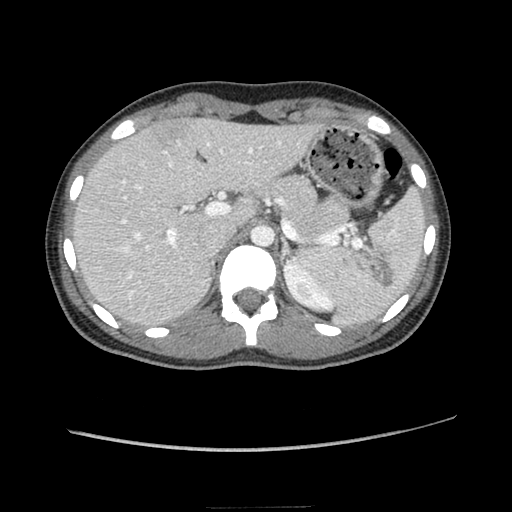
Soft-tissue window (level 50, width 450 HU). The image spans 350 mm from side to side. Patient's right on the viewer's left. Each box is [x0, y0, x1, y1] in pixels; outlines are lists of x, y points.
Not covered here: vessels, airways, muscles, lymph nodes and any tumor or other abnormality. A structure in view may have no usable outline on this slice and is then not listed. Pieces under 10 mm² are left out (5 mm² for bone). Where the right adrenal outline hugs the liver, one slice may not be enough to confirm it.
Pediatric CT, axial slice, 15-year-old girl, contrast-enhanced.
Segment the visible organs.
[{"structure": "liver", "location": ["outline 184,118 248,125 319,123 323,126 293,165 250,192 258,201 257,209 210,257 210,279 201,299 167,321 136,323 107,309 89,289 74,244 76,208 92,168 110,148 153,124"]},
{"structure": "right adrenal gland", "location": ["[211, 256, 215, 279]"]},
{"structure": "spinal canal", "location": ["[237, 287, 260, 308]"]},
{"structure": "pancreas", "location": ["outline 289,175 302,176 308,180 313,186 317,198 321,201 330,197 338,199 348,209 348,218 334,230 322,233 316,242 308,242 300,237 285,215 285,202 278,197 262,195 257,190 263,184"]},
{"structure": "left adrenal gland", "location": ["[280, 235, 290, 265]"]},
{"structure": "left kidney", "location": ["outline 290,257 296,258 331,296 333,300 333,307 330,311 318,311 311,309 300,303 290,293 286,284 284,273 285,263"]},
{"structure": "spleen", "location": ["outline 412,186 419,194 423,223 417,265 410,280 393,302 376,316 360,322 332,321 335,308 332,295 301,262 295,250 305,246 331,246 369,251 373,247 369,229"]},
{"structure": "stomach", "location": ["outline 331,125 349,126 360,131 374,143 381,155 381,186 373,203 365,209 355,209 342,201 319,183 308,168 307,152 311,142 322,129"]},
{"structure": "large intestine", "location": ["[382, 146, 403, 181]"]},
{"structure": "bones", "location": ["[63, 238, 76, 269]", "[69, 176, 83, 200]", "outline 94,304 97,304 108,311 112,315 118,326 115,328 102,320 95,312 93,308", "[111, 120, 134, 139]", "[145, 327, 168, 338]", "outline 241,245 255,246 266,251 273,260 276,270 274,282 266,290 248,286 232,295 233,302 249,318 258,313 261,306 269,300 269,294 273,295 277,308 276,316 259,324 254,345 246,343 245,331 240,324 228,321 221,314 222,294 219,277 222,266 228,254", "[315, 323, 340, 336]", "[367, 116, 389, 133]", "outline 406,294 408,295 408,299 405,305 393,317 386,321 382,321 388,309 398,299", "[411, 164, 426, 187]", "[423, 225, 435, 254]"]},
{"structure": "skin surface", "location": ["outline 211,80 246,84 311,80 336,84 366,96 387,110 425,151 447,205 451,229 449,256 429,311 400,344 377,355 322,369 254,366 174,369 106,351 88,341 72,326 54,291 45,246 50,206 65,167 102,124 132,102 169,86"]}]